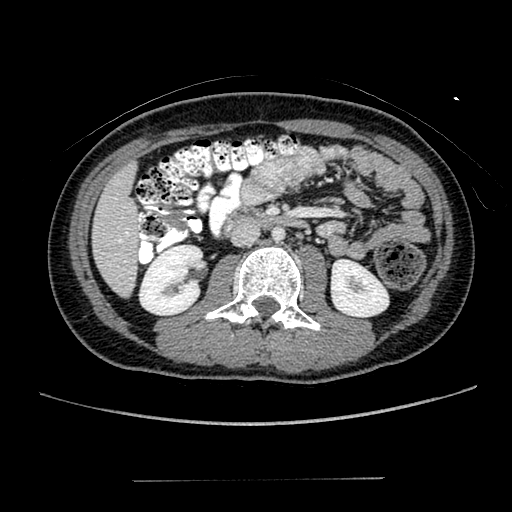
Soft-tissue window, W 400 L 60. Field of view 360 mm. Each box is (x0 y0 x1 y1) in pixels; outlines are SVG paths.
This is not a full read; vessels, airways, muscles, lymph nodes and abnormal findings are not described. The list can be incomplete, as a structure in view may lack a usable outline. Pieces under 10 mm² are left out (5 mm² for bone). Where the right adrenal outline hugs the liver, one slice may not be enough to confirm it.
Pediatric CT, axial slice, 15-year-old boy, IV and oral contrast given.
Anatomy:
Liver: outline M132 162L135 163V173L129 195L137 208L139 231L135 280L129 295L123 297L111 288L100 273L94 259L91 237L96 207L104 188L119 170Z
Large bowel: outline M289 132L296 134L301 141V147L293 154L265 159L241 172L230 170L211 178L199 176L193 204L202 220V230L167 247L146 263L139 261L141 213L133 187L141 174L158 164L163 156L204 136H267L277 140Z; (374 237 426 289)
Right kidney: outline M184 244L197 246L203 255L199 263L188 273V276L200 287L199 296L188 308L179 313L173 315L151 313L141 305L139 300V291L145 273L153 260L162 252L173 246Z
Small bowel: outline M338 142L349 149L357 145L370 150L398 164L413 177L424 193L420 213L425 218V227L430 230L428 241L420 242L393 234L378 242L362 259L332 256L325 239L314 234V229L321 223L331 218L341 220L345 224L342 235L361 241L380 226L402 220L407 209L400 202L405 196L402 190L394 193L382 190L373 176L360 174L357 167L346 159L329 162L322 175L310 177L261 205L243 203L236 206L218 237L209 232L208 217L199 212L197 203L203 183L209 182L218 190L229 173L236 172L246 177L253 168L268 161L293 157L306 146Z; (342 178 371 208)
Duodenum: outline M245 215L299 219L303 220L305 224L301 226L272 225L265 228L253 220L245 219L235 224L231 229L230 234L223 233L226 223L229 219Z
Vertebral canal: (252 295 280 316)
Left kidney: outline M341 258L352 260L361 265L384 286L389 303L382 312L368 317H358L347 315L335 307L331 297V270L334 262Z
Bone: outline M261 248H280L292 259L299 271L300 280L296 304L305 315L319 325L317 329L303 326L285 327L273 318L280 308L279 302L273 296L265 294L252 301L257 313L243 322L231 321L224 317L212 319L206 317L209 312L234 299L238 282L236 274L239 268L250 254Z
Body surface (skin): outline M224 92H285L372 106L406 122L444 160L465 196L473 229L475 257L471 284L463 306L451 326L433 345L410 359L360 377L298 387L230 378L179 379L130 371L101 360L78 340L58 309L48 273L50 224L66 181L88 150L124 120L162 104Z